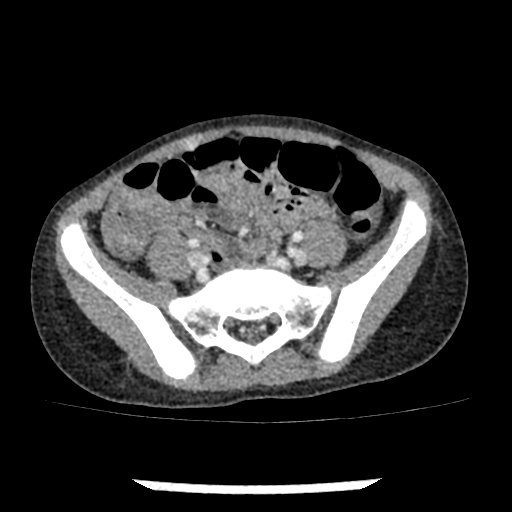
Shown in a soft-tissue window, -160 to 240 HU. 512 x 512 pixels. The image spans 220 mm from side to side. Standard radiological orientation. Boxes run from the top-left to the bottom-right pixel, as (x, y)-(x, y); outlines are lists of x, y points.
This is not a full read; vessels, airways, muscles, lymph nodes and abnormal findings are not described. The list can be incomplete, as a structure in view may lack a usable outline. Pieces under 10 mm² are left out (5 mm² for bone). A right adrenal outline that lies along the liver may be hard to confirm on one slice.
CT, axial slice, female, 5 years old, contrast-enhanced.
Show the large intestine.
Outline (169, 158) (182, 160) (191, 170) (193, 185) (190, 193) (182, 199) (157, 206) (149, 227) (148, 245) (140, 257) (128, 260) (111, 254) (103, 242) (101, 219) (115, 184) (137, 164); outline (284, 140) (336, 144) (359, 156) (377, 179) (382, 195) (381, 222) (372, 236) (358, 241) (348, 239) (338, 208) (324, 193) (289, 183) (280, 175) (277, 159).
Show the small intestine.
Outline (223, 136) (278, 139) (280, 144) (275, 168) (280, 179) (290, 186) (325, 196) (336, 209) (339, 219) (308, 221) (289, 233) (261, 260) (225, 267) (215, 267) (207, 247) (191, 235) (172, 230) (153, 233) (151, 229) (158, 208) (184, 200) (194, 189) (194, 172) (181, 155) with a hole (197, 214) (227, 229) (235, 229) (248, 222) (262, 225) (254, 238) (239, 239) (198, 227) (193, 221).
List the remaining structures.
- Bones: outline (71, 224) (80, 227) (96, 261) (120, 287) (160, 311) (172, 333) (194, 361) (192, 372) (185, 378) (177, 379) (168, 375) (133, 320) (108, 295) (71, 265) (60, 241) (65, 228); outline (257, 268) (275, 270) (304, 286) (325, 286) (331, 293) (329, 302) (309, 332) (301, 338) (288, 339) (258, 362) (248, 361) (217, 345) (205, 346) (170, 313) (168, 307) (172, 300) (195, 294) (222, 274) (234, 269) with a hole (273, 311) (281, 317) (282, 324) (273, 335) (255, 346) (236, 341) (221, 326) (228, 315) (255, 319); outline (408, 201) (415, 202) (423, 212) (426, 221) (425, 233) (401, 257) (372, 294) (361, 314) (347, 354) (336, 361) (323, 359) (319, 351) (341, 290) (366, 274) (386, 253) (397, 233)
- Skin surface: outline (240, 115) (278, 115) (318, 122) (400, 154) (424, 169) (451, 207) (467, 259) (465, 302) (455, 329) (438, 352) (405, 373) (312, 397) (167, 410) (119, 404) (93, 395) (71, 380) (54, 362) (35, 324) (30, 291) (31, 267) (38, 236) (47, 216) (71, 189) (152, 140) (198, 122)